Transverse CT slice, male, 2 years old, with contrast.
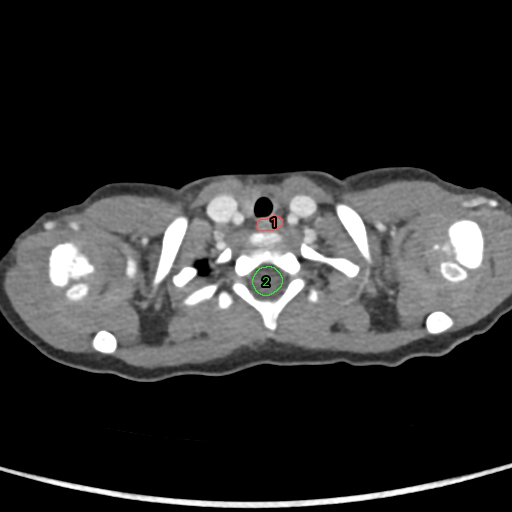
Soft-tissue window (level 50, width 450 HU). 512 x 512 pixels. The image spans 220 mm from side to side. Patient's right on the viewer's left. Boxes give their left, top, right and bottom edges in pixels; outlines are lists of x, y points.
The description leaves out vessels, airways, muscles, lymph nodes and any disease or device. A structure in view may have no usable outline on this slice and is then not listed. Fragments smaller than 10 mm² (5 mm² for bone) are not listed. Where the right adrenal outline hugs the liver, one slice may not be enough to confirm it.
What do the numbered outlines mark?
1: esophagus
2: spinal canal
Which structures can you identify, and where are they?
[{"structure": "spinal canal", "location": ["left=252, top=266, right=282, bottom=295"]},
{"structure": "right lung", "location": ["left=197, top=261, right=207, bottom=274"]},
{"structure": "esophagus", "location": ["left=257, top=215, right=282, bottom=230"]},
{"structure": "bones", "location": ["left=50, top=243, right=93, bottom=286", "left=67, top=284, right=87, bottom=299", "left=93, top=331, right=116, bottom=352", "outline (177, 218) (185, 219) (185, 232) (169, 270) (156, 283) (155, 278) (161, 256) (164, 234) (168, 227)", "left=173, top=267, right=195, bottom=287", "left=185, top=285, right=215, bottom=304", "left=217, top=248, right=231, bottom=262", "left=219, top=293, right=231, bottom=308", "outline (297, 278) (302, 280) (303, 286) (277, 314) (274, 320) (275, 327) (273, 329) (266, 326) (262, 314) (241, 297) (233, 288) (233, 286) (236, 283) (243, 284) (254, 299) (261, 302) (273, 303) (276, 302) (284, 294) (289, 284)", "outline (266, 250) (272, 253) (277, 252) (281, 255) (290, 252) (294, 255) (297, 260) (299, 264) (299, 269) (294, 274) (291, 274) (271, 261) (262, 261) (247, 274) (241, 276) (237, 274) (235, 266) (236, 261) (240, 256) (251, 256) (255, 252)", "left=251, top=234, right=278, bottom=243", "outline (303, 243) (325, 258) (343, 258) (351, 262) (358, 267) (358, 272) (354, 276) (350, 277) (325, 261) (310, 259) (303, 256) (301, 253) (301, 246)", "outline (340, 205) (344, 205) (350, 208) (361, 219) (366, 234) (369, 255) (368, 259) (362, 254) (339, 218) (337, 207)", "left=426, top=311, right=452, bottom=333", "left=441, top=262, right=466, bottom=281", "left=448, top=220, right=483, bottom=268"]},
{"structure": "skin surface", "location": ["outline (383, 167) (418, 168) (456, 184) (484, 188) (510, 198) (510, 314) (445, 353) (394, 365) (265, 365) (224, 375) (139, 381) (60, 363) (42, 353) (1, 320) (1, 252) (40, 217) (71, 205) (104, 186) (123, 182) (176, 185) (230, 173) (309, 170) (343, 175)"]}]